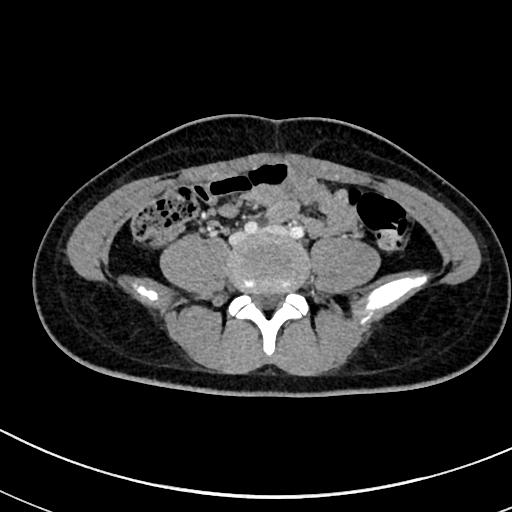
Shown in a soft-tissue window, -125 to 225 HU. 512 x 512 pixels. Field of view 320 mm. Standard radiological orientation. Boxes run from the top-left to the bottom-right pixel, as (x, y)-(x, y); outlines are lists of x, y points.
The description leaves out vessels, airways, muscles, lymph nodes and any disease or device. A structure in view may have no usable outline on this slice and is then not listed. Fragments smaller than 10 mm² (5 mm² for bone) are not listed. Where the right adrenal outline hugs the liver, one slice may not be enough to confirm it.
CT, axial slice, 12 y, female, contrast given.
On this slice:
Large intestine: outline (186, 183) (191, 186) (199, 204) (198, 215) (185, 222) (185, 229) (179, 237) (159, 249) (150, 249) (139, 243) (131, 232) (132, 217) (141, 208) (167, 190); outline (353, 188) (378, 192) (397, 201) (407, 210) (410, 227) (407, 242) (402, 250) (386, 250) (378, 246) (372, 233) (362, 224) (353, 206) (348, 201) (348, 191); about 21.4 cm² on this slice
Small intestine: outline (271, 161) (286, 161) (297, 166) (318, 179) (332, 193) (346, 188) (346, 200) (363, 233) (358, 237) (330, 234) (311, 239) (301, 221) (292, 219) (270, 223) (263, 207) (246, 200) (239, 206) (235, 217) (224, 217) (218, 212) (219, 206) (235, 199) (238, 193) (222, 195) (216, 204) (209, 205) (192, 187) (193, 183) (220, 180) with a hole (315, 202) (318, 210) (327, 216) (325, 220) (308, 217) (299, 211) (302, 205); about 26.6 cm² on this slice
Skeleton: (138, 287)-(156, 299); outline (291, 293) (303, 297) (307, 304) (307, 311) (298, 318) (289, 318) (285, 320) (280, 325) (275, 335) (274, 350) (270, 354) (267, 354) (263, 349) (263, 336) (258, 325) (249, 318) (238, 318) (234, 314) (232, 315) (229, 311) (230, 304) (237, 297) (246, 295) (262, 315) (267, 320) (270, 320) (285, 303) (286, 297); outline (418, 277) (425, 277) (425, 280) (418, 286) (411, 287) (398, 298) (385, 305) (373, 309) (367, 308) (369, 297) (376, 289) (396, 280) (404, 278) (415, 279)
Outer skin contour: outline (222, 114) (270, 118) (316, 116) (355, 124) (399, 146) (455, 187) (490, 224) (510, 262) (510, 317) (488, 353) (465, 372) (434, 385) (403, 391) (326, 397) (240, 397) (172, 389) (106, 375) (66, 354) (42, 325) (32, 290) (34, 261) (50, 222) (79, 188) (122, 157) (182, 124)